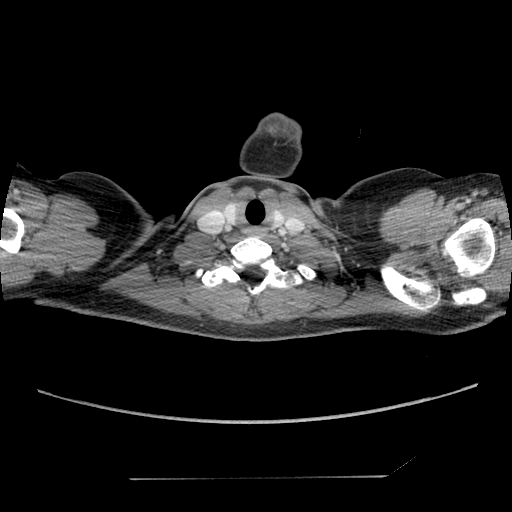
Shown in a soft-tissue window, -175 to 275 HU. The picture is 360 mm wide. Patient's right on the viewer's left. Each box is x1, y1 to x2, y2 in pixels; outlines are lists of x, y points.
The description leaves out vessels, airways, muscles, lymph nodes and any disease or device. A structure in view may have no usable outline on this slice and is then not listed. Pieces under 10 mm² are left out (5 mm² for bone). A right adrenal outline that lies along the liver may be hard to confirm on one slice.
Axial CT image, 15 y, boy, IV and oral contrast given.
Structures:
Spinal canal: x1=241 y1=266 x2=265 y2=284
Esophagus: x1=245 y1=227 x2=265 y2=235
Bones: x1=1 y1=208 x2=24 y2=253; x1=202 y1=265 x2=239 y2=287; x1=231 y1=237 x2=271 y2=263; outline [270, 259, 273, 260, 274, 264, 282, 272, 286, 272, 289, 274, 297, 274, 301, 279, 301, 282, 294, 287, 276, 287, 268, 283, 260, 291, 253, 293, 252, 291, 262, 283, 269, 271, 262, 267, 261, 265]; x1=298 y1=265 x2=314 y2=279; outline [388, 266, 390, 266, 406, 278, 414, 279, 416, 281, 425, 280, 436, 288, 437, 298, 434, 303, 427, 309, 421, 310, 397, 298, 386, 285, 383, 277, 383, 270]; x1=444 y1=218 x2=495 y2=279; x1=453 y1=288 x2=485 y2=304
Skin surface: outline [271, 114, 287, 116, 298, 125, 301, 155, 293, 178, 315, 196, 337, 196, 360, 180, 399, 168, 419, 168, 441, 176, 480, 172, 493, 175, 501, 186, 510, 215, 510, 296, 502, 313, 483, 327, 446, 335, 362, 329, 275, 341, 236, 341, 85, 315, 13, 299, 1, 291, 1, 214, 13, 177, 19, 170, 42, 178, 56, 178, 71, 172, 98, 174, 124, 189, 150, 215, 164, 218, 181, 212, 207, 186, 236, 174, 244, 143, 261, 120]